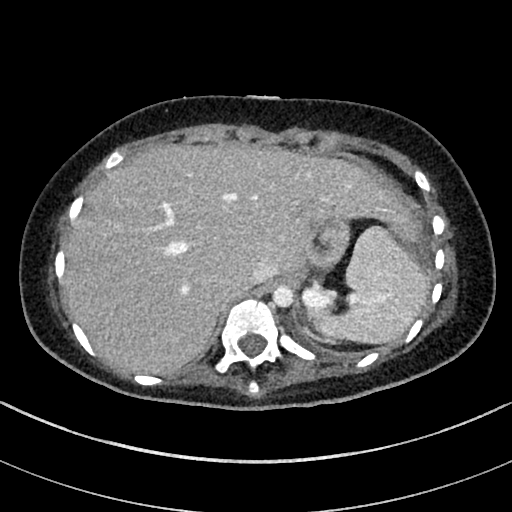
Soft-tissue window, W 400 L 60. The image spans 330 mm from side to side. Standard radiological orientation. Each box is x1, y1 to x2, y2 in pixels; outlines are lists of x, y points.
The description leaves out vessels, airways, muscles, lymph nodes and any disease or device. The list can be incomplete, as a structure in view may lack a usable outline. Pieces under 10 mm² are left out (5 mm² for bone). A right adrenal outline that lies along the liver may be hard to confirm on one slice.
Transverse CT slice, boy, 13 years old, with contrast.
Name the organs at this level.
Liver, right adrenal gland, spinal canal, left adrenal gland, stomach, pancreas and spleen.
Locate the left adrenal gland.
Outline [304, 326, 312, 333, 322, 338, 335, 340, 335, 342, 325, 343, 313, 338, 306, 333, 303, 328].
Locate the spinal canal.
Outline [248, 333, 258, 334, 265, 339, 266, 345, 260, 352, 251, 355, 245, 353, 240, 349, 238, 345, 238, 340, 242, 335].
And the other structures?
Liver: outline [170, 147, 252, 149, 340, 160, 362, 170, 390, 192, 416, 219, 419, 230, 411, 235, 372, 216, 324, 214, 311, 225, 305, 236, 305, 262, 292, 269, 272, 262, 256, 264, 251, 270, 251, 284, 232, 290, 223, 299, 209, 337, 191, 359, 162, 371, 122, 367, 94, 346, 68, 304, 65, 290, 66, 246, 86, 199, 102, 179, 141, 154]; about 185.8 cm² on this slice
Right adrenal gland: outline [234, 291, 223, 309, 220, 310, 222, 304, 228, 296]
Stomach: outline [329, 215, 340, 216, 347, 221, 349, 238, 345, 251, 341, 257, 332, 265, 321, 267, 315, 265, 309, 260, 306, 253, 306, 240, 314, 224, 320, 218]; about 7.5 cm² on this slice
Pancreas: outline [331, 304, 334, 304, 334, 306, 330, 313, 319, 317, 314, 322, 308, 317, 306, 310, 307, 307, 322, 308]; about 1.2 cm² on this slice
Spleen: outline [372, 226, 385, 228, 419, 267, 426, 288, 423, 305, 409, 326, 389, 341, 360, 342, 326, 335, 318, 329, 319, 319, 342, 315, 358, 301, 357, 293, 346, 282, 346, 273, 358, 238]; about 31.6 cm² on this slice
Skeleton: x1=55 y1=252 x2=64 y2=276; x1=69 y1=197 x2=82 y2=219; outline [74, 324, 77, 325, 83, 332, 93, 354, 88, 352, 76, 337, 73, 328]; x1=106 y1=152 x2=122 y2=167; x1=135 y1=375 x2=160 y2=385; outline [246, 300, 255, 300, 268, 308, 273, 324, 277, 329, 276, 345, 279, 355, 273, 361, 265, 359, 254, 366, 246, 359, 233, 361, 224, 371, 220, 371, 216, 366, 226, 353, 222, 333, 226, 327, 231, 310] with a hole [246, 332, 260, 333, 268, 341, 265, 349, 252, 359, 248, 358, 236, 343, 238, 338]; x1=250 y1=383 x2=257 y2=392; outline [283, 335, 289, 337, 298, 345, 312, 353, 314, 357, 312, 359, 305, 359, 288, 350, 282, 345, 280, 341]; x1=358 y1=353 x2=377 y2=366; x1=406 y1=320 x2=421 y2=341; x1=415 y1=172 x2=429 y2=190; x1=432 y1=284 x2=441 y2=302; x1=433 y1=216 x2=444 y2=233; x1=435 y1=250 x2=444 y2=268
Outer skin contour: outline [208, 95, 359, 102, 400, 114, 434, 136, 466, 177, 491, 237, 495, 295, 489, 317, 476, 339, 450, 362, 403, 385, 343, 403, 259, 412, 227, 411, 127, 397, 85, 379, 52, 357, 28, 327, 18, 278, 22, 236, 38, 196, 55, 172, 77, 150, 114, 122, 158, 102]